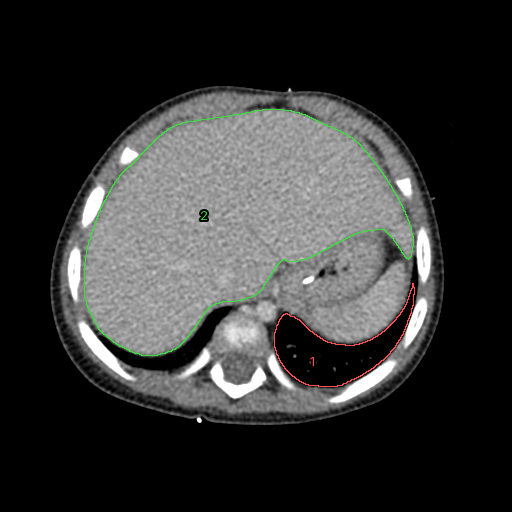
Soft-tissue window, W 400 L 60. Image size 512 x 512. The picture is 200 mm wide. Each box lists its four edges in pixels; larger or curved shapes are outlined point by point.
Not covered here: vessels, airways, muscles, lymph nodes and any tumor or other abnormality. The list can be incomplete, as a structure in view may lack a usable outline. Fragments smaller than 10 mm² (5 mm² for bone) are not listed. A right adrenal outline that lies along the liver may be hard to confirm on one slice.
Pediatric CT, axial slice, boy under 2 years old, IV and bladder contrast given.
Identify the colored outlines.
1: left lung
2: liver
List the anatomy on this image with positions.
| Structure | Location |
|---|---|
| Spinal canal | left=222, top=352, right=254, bottom=383 |
| Right lung | outline (219, 310) (223, 310) (223, 313) (213, 321) (213, 327) (208, 338) (202, 344) (198, 343) (195, 340) (197, 334) (210, 317) |
| Left lung | outline (412, 283) (413, 305) (403, 334) (390, 353) (362, 375) (337, 386) (308, 385) (292, 376) (280, 362) (274, 347) (274, 332) (283, 314) (299, 319) (328, 342) (358, 344) (379, 334) (396, 318) (407, 301); 8.7 cm² |
| Liver | outline (262, 109) (305, 114) (358, 142) (381, 170) (405, 211) (413, 236) (411, 256) (406, 258) (383, 229) (358, 232) (306, 259) (283, 259) (258, 293) (245, 299) (212, 305) (186, 339) (171, 351) (141, 355) (119, 346) (98, 329) (84, 298) (86, 248) (98, 212) (112, 185) (168, 128) (182, 122); 75.0 cm² |
| Spleen | outline (395, 260) (401, 260) (405, 265) (405, 293) (395, 316) (377, 333) (359, 341) (338, 342) (320, 335) (308, 324) (306, 317) (310, 309) (331, 306) (358, 296) (372, 286); 6.4 cm² |
| Stomach | outline (373, 232) (383, 243) (385, 259) (378, 276) (358, 293) (330, 304) (310, 306) (283, 293) (273, 284) (274, 276) (281, 267) (307, 262) (350, 238); 7.8 cm² |
| Bones | left=68, top=248, right=80, bottom=299; outline (81, 322) (87, 325) (99, 341) (115, 358) (119, 366) (132, 379) (127, 379) (114, 371) (93, 352) (82, 337) (79, 325); left=82, top=186, right=104, bottom=226; left=120, top=147, right=137, bottom=163; outline (204, 350) (206, 350) (209, 354) (209, 358) (207, 361) (195, 371) (187, 375) (183, 375) (197, 361); outline (217, 363) (221, 367) (223, 379) (226, 382) (235, 385) (246, 384) (251, 380) (255, 371) (259, 367) (265, 375) (265, 379) (260, 385) (254, 389) (239, 397) (233, 398) (224, 391) (212, 378) (210, 372); left=226, top=325, right=256, bottom=342; outline (271, 355) (273, 355) (275, 358) (275, 361) (279, 369) (284, 377) (290, 383) (291, 387) (288, 387) (283, 384) (271, 370) (268, 364) (268, 360); outline (388, 361) (393, 361) (395, 364) (391, 370) (377, 383) (344, 401) (330, 401) (332, 398) (344, 392) (352, 384); left=396, top=178, right=411, bottom=196; left=404, top=298, right=426, bottom=345; left=416, top=229, right=430, bottom=281 |
| Skin surface | outline (223, 85) (315, 91) (349, 99) (383, 119) (406, 144) (419, 167) (438, 226) (443, 298) (432, 337) (419, 362) (395, 390) (374, 403) (336, 416) (291, 424) (230, 424) (176, 416) (129, 403) (98, 388) (79, 371) (59, 337) (51, 305) (51, 268) (62, 225) (85, 178) (113, 140) (140, 115) (182, 93) |